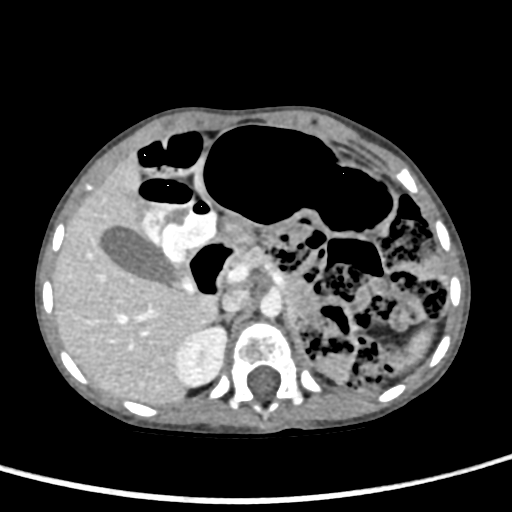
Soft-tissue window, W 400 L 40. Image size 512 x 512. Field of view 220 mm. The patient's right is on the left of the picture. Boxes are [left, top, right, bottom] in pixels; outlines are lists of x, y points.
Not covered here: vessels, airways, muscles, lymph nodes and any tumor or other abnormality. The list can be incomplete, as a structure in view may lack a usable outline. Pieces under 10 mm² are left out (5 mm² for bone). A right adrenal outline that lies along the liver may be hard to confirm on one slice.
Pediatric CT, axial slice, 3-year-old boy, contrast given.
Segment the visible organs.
[{"structure": "vertebral canal", "location": ["[250, 368, 277, 396]"]},
{"structure": "liver", "location": ["outline 130,154 134,156 138,170 135,184 138,227 120,222 106,225 96,238 99,252 134,278 174,289 196,300 214,301 216,305 212,322 186,334 178,342 173,355 173,370 185,393 181,398 166,403 117,397 97,387 69,353 55,310 54,271 66,229 83,202"], "area": "area 36.3 cm²"},
{"structure": "gallbladder", "location": ["outline 113,224 128,226 138,231 167,257 176,269 180,280 171,284 155,283 132,275 112,262 101,251 98,239 101,232 107,226"], "area": "area 5.3 cm²"},
{"structure": "spleen", "location": ["[405, 324, 435, 368]"], "area": "area 1.5 cm²"},
{"structure": "stomach", "location": ["outline 246,122 278,124 321,136 344,158 380,175 392,186 395,193 393,211 379,227 367,234 329,231 308,210 272,226 255,225 222,211 202,186 202,161 207,148 220,132"], "area": "area 28.4 cm²"},
{"structure": "pancreas", "location": ["[226, 246, 263, 273]"]},
{"structure": "duodenum", "location": ["outline 223,216 231,216 249,224 254,231 255,240 245,249 236,253 226,265 222,274 220,294 213,298 202,297 194,288 188,273 187,259 199,246 219,235", "[288, 287, 315, 313]"], "area": "area 6.3 cm²"},
{"structure": "small bowel", "location": ["outline 340,355 347,355 349,357 349,360 341,383 339,385 326,375 317,371 315,365 328,358"], "area": "area 1.2 cm²"},
{"structure": "large bowel", "location": ["outline 186,129 198,130 207,139 199,163 198,180 217,212 215,236 196,246 184,260 194,295 175,287 182,282 177,265 142,231 137,191 140,175 137,148", "outline 401,191 409,192 419,202 443,254 449,282 447,307 438,321 426,319 403,332 382,324 370,327 366,334 376,338 385,349 400,352 401,370 374,390 348,389 343,383 351,361 349,353 312,362 301,358 291,320 313,313 318,306 316,297 302,283 288,284 285,275 267,258 258,237 262,229 280,226 304,214 311,214 331,234 367,236 392,217"], "area": "area 53.8 cm²"},
{"structure": "right adrenal", "location": ["[216, 312, 235, 325]"]},
{"structure": "right kidney", "location": ["[175, 326, 226, 387]"], "area": "area 4.4 cm²"},
{"structure": "bone", "location": ["[43, 282, 52, 312]", "[53, 225, 64, 250]", "[61, 352, 86, 383]", "[124, 401, 155, 416]", "[211, 376, 229, 397]", "outline 260,323 277,329 287,343 289,356 295,367 296,390 301,398 299,403 295,403 292,397 279,398 277,396 281,383 280,373 271,365 261,363 250,370 246,376 246,385 252,398 239,401 236,407 231,404 236,394 232,376 236,343 246,328", "[301, 370, 319, 391]", "[379, 385, 404, 401]", "[397, 169, 416, 192]", "[430, 336, 449, 365]", "[436, 222, 449, 249]", "[450, 277, 460, 305]"]},
{"structure": "body surface (skin)", "location": ["outline 283,106 321,108 349,118 393,143 425,177 453,223 469,272 467,322 453,360 423,393 390,413 356,425 286,431 259,438 224,439 145,429 112,417 86,400 67,382 52,360 39,328 34,293 36,267 44,234 56,206 78,173 104,145 146,118 185,107 249,111"]}]